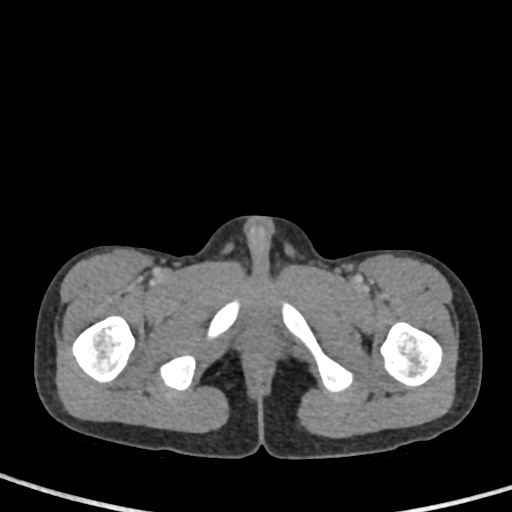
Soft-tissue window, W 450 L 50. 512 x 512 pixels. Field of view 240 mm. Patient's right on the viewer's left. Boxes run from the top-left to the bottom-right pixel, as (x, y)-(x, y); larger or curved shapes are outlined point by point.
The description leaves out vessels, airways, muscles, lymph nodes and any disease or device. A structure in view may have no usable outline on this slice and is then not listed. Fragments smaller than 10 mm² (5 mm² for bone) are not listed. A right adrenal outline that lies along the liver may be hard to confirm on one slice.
Pediatric CT, axial slice, 7-year-old boy, contrast given.
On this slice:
| Organ or tissue | Where |
|---|---|
| Rectum | (248, 352)-(267, 379) |
| Right proximal femur | outline (111, 316) (120, 317) (126, 322) (134, 338) (134, 343) (125, 364) (118, 373) (107, 381) (99, 381) (80, 365) (74, 352) (74, 345) (78, 337) (86, 329) |
| Left proximal femur | outline (398, 322) (404, 322) (429, 335) (436, 341) (440, 349) (439, 363) (434, 372) (425, 381) (417, 385) (409, 385) (400, 381) (388, 372) (384, 366) (384, 359) (380, 349) (392, 326) |
| Other bones | outline (186, 355) (191, 356) (194, 359) (195, 365) (189, 385) (186, 388) (179, 390) (165, 383) (161, 376) (160, 369) (163, 365) (173, 359); outline (235, 301) (238, 304) (238, 309) (233, 322) (224, 331) (215, 336) (209, 336) (208, 332) (211, 322) (215, 315) (227, 304); outline (284, 304) (290, 305) (302, 316) (321, 351) (351, 374) (351, 382) (348, 386) (338, 391) (331, 391) (324, 385) (318, 364) (311, 350) (288, 328) (284, 322) (282, 312) |
| Outer skin contour | outline (243, 216) (271, 216) (289, 221) (302, 230) (319, 250) (330, 256) (371, 250) (411, 250) (431, 256) (449, 268) (473, 302) (481, 333) (481, 380) (468, 413) (442, 434) (397, 449) (351, 457) (300, 460) (268, 455) (218, 459) (141, 449) (84, 435) (55, 419) (42, 403) (36, 388) (34, 343) (42, 300) (62, 266) (81, 252) (99, 246) (135, 246) (173, 254) (188, 253) (201, 246) (221, 226) |